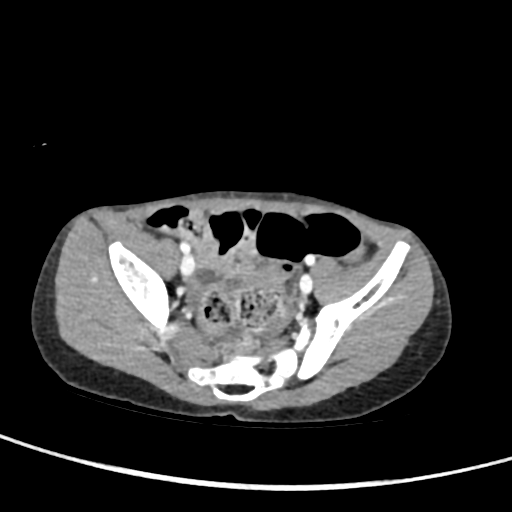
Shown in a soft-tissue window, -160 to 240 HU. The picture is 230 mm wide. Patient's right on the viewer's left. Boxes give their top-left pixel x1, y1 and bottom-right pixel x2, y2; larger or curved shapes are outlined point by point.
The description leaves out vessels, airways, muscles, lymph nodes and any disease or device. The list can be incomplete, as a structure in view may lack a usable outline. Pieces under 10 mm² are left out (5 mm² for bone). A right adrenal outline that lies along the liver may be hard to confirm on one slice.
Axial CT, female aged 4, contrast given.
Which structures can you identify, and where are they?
- Small intestine: outline [250, 205, 261, 210, 252, 238, 255, 254, 264, 261, 299, 267, 301, 271, 295, 288, 291, 290, 279, 282, 267, 281, 229, 291, 213, 285, 197, 293, 190, 292, 186, 288, 186, 279, 196, 268, 193, 246, 205, 232, 206, 213, 209, 210]
- Large intestine: x1=143 y1=203 x2=204 y2=239; outline [272, 283, 282, 287, 288, 300, 288, 309, 279, 321, 263, 332, 255, 333, 234, 327, 220, 337, 211, 337, 199, 329, 197, 313, 207, 290, 216, 288, 228, 294, 237, 289]; outline [267, 210, 296, 214, 319, 210, 338, 212, 351, 220, 362, 232, 365, 240, 364, 254, 356, 262, 314, 253, 308, 253, 298, 264, 265, 259, 256, 251, 255, 233, 260, 218]
- Rectum: x1=223 y1=331 x2=254 y2=353
- Bones: outline [117, 241, 161, 278, 168, 298, 168, 315, 164, 326, 157, 328, 149, 321, 133, 304, 117, 280, 109, 255, 110, 245]; outline [303, 323, 306, 324, 309, 337, 301, 349, 294, 350, 297, 361, 295, 370, 283, 379, 280, 386, 268, 389, 251, 400, 221, 399, 213, 392, 213, 389, 216, 388, 229, 396, 243, 395, 255, 388, 252, 384, 234, 382, 200, 385, 192, 380, 188, 374, 191, 368, 210, 370, 229, 363, 237, 356, 242, 356, 259, 358, 259, 361, 252, 367, 260, 375, 271, 376, 277, 368, 277, 362, 273, 356, 295, 348, 296, 338, 302, 329]; outline [399, 241, 406, 243, 409, 249, 389, 287, 350, 323, 321, 368, 307, 378, 300, 378, 298, 372, 306, 350, 316, 333, 316, 317, 321, 309, 328, 304, 348, 298, 360, 290, 377, 273]
- Skin surface: outline [204, 191, 299, 193, 393, 222, 411, 231, 436, 260, 449, 295, 449, 338, 436, 364, 413, 389, 380, 409, 350, 419, 313, 423, 257, 423, 175, 415, 101, 397, 65, 382, 42, 357, 31, 323, 36, 283, 59, 232, 70, 220, 91, 208, 163, 202]